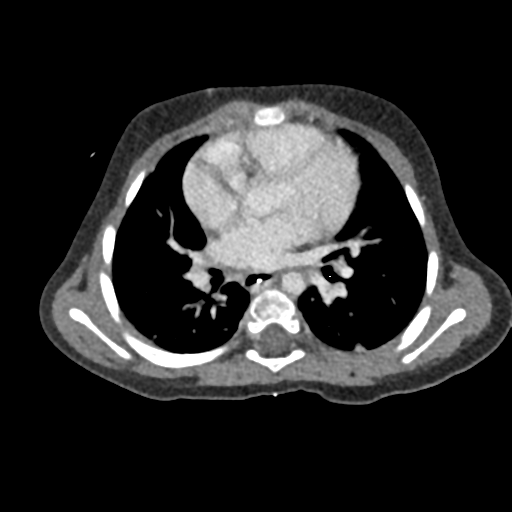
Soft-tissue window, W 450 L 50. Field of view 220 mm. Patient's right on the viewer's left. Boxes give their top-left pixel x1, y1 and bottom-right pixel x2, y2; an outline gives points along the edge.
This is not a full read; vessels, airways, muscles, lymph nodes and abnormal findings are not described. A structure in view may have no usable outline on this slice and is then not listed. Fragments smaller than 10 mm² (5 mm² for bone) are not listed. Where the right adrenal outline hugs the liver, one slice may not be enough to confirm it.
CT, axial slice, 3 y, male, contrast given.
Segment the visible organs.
- Spinal canal: outline [271, 324, 277, 324, 281, 326, 289, 335, 289, 346, 284, 352, 279, 354, 267, 353, 263, 351, 260, 347, 260, 338, 262, 332, 266, 327]
- Right lung: outline [194, 139, 199, 143, 185, 163, 180, 188, 183, 201, 203, 232, 205, 241, 199, 248, 186, 247, 177, 241, 173, 234, 174, 216, 171, 211, 169, 234, 165, 239, 173, 251, 189, 260, 189, 266, 180, 275, 202, 294, 195, 301, 185, 303, 182, 309, 193, 309, 196, 319, 207, 297, 212, 301, 209, 315, 214, 320, 218, 308, 227, 306, 228, 296, 222, 289, 233, 282, 247, 293, 248, 301, 235, 330, 223, 342, 202, 351, 172, 351, 157, 343, 154, 334, 149, 337, 139, 330, 121, 307, 114, 286, 114, 250, 120, 226, 146, 179, 171, 150]
- Left lung: outline [348, 131, 364, 136, 398, 177, 422, 229, 428, 252, 425, 293, 419, 309, 398, 336, 370, 351, 342, 351, 324, 344, 310, 331, 296, 304, 307, 286, 327, 290, 336, 284, 340, 275, 347, 273, 328, 250, 350, 214, 358, 187, 356, 160, 344, 141, 344, 134]
- Heart: outline [287, 123, 318, 128, 350, 151, 358, 176, 351, 210, 339, 230, 326, 239, 260, 258, 228, 255, 213, 246, 186, 199, 183, 190, 186, 168, 196, 152, 222, 132]
- Esophagus: x1=243 y1=271 x2=277 y2=287
- Bones: outline [72, 308, 82, 311, 108, 339, 125, 350, 128, 353, 129, 357, 122, 357, 85, 324, 72, 318, 69, 314, 69, 311]; x1=100 y1=273 x2=119 y2=321; x1=102 y1=226 x2=115 y2=263; outline [125, 334, 153, 348, 173, 354, 200, 354, 205, 352, 211, 352, 221, 348, 223, 350, 209, 361, 200, 364, 183, 367, 167, 367, 156, 364, 141, 355, 129, 344, 125, 337]; x1=126 y1=172 x2=144 y2=204; outline [249, 350, 254, 350, 260, 357, 266, 359, 285, 358, 295, 350, 300, 350, 304, 354, 300, 358, 274, 371, 266, 365, 263, 365, 257, 361, 250, 359, 246, 355, 246, 353]; outline [268, 289, 279, 290, 291, 300, 294, 307, 294, 313, 291, 316, 291, 319, 297, 320, 299, 328, 295, 333, 288, 331, 280, 323, 275, 321, 268, 323, 257, 333, 252, 333, 249, 330, 248, 322, 253, 322, 255, 320, 248, 311, 250, 304, 256, 296]; x1=255 y1=108 x2=283 y2=125; outline [425, 307, 429, 307, 430, 312, 422, 330, 410, 344, 402, 349, 398, 349, 398, 346, 402, 341, 402, 336, 404, 332, 420, 311]; outline [458, 308, 461, 308, 465, 311, 465, 316, 461, 320, 448, 326, 412, 360, 407, 363, 405, 363, 402, 360, 406, 355, 413, 352, 424, 344, 439, 329, 448, 316, 455, 309]; x1=406 y1=185 x2=424 y2=224; x1=427 y1=252 x2=438 y2=293
- Skin surface: outline [300, 83, 336, 84, 372, 93, 395, 105, 412, 121, 433, 156, 447, 204, 461, 236, 482, 261, 510, 283, 510, 336, 478, 363, 440, 383, 361, 404, 338, 403, 301, 392, 234, 400, 155, 399, 92, 373, 58, 349, 42, 325, 42, 294, 98, 189, 122, 133, 134, 117, 157, 102, 195, 90]